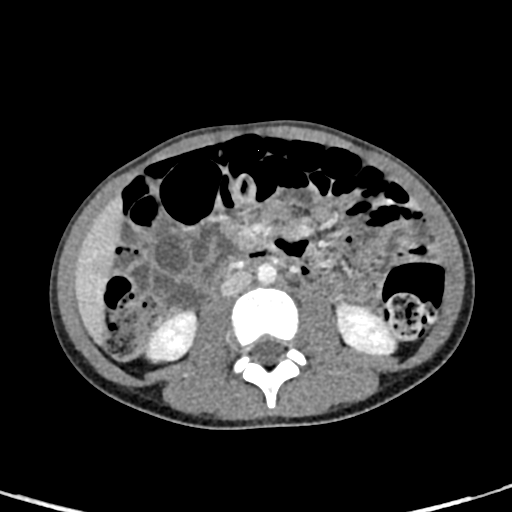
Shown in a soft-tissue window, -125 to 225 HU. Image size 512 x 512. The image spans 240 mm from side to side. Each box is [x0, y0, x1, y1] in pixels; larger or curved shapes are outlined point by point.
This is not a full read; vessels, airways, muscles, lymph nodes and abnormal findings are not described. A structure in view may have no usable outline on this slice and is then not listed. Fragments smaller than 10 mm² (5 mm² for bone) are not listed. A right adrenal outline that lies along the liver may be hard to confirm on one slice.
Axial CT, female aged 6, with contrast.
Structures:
Liver: outline 113,196 119,197 118,227 104,281 102,340 100,344 97,344 88,334 78,312 74,292 74,274 84,237 96,216; 8.4 cm². Large intestine: outline 117,272 126,275 140,291 153,291 169,306 182,308 159,323 149,334 142,353 125,363 115,361 102,348 106,281 111,274; outline 236,156 269,163 277,176 277,188 274,194 263,203 237,215 228,215 218,204 218,188 226,164; outline 265,136 295,138 347,148 358,154 362,158 363,164 355,174 339,178 331,178 320,169 303,171 286,157 269,152 264,140; outline 405,260 440,261 447,268 445,294 437,321 424,336 412,341 399,340 381,317 379,310 379,290 386,271 392,264; 30.7 cm². Small intestine at outline 243,132 260,135 267,152 284,158 305,173 319,170 330,179 343,179 355,176 365,162 378,167 398,181 422,209 437,234 443,259 418,257 390,263 379,281 374,310 356,303 334,305 316,289 286,281 268,262 227,275 197,311 168,302 155,289 141,288 125,271 110,272 120,228 120,195 124,185 154,160 with a hole 237,154 269,161 278,173 279,187 266,203 240,216 229,217 219,210 215,195 223,166; 77.7 cm². The right kidney is at outline 192,310 195,313 197,323 195,336 190,347 176,359 157,363 149,361 145,356 145,351 155,330 170,318 182,312; 4.1 cm². Left kidney: outline 342,305 360,306 377,316 391,332 396,343 395,350 390,355 382,356 357,351 350,347 342,338 337,324 336,310; 4.8 cm². Bones: outline 258,288 282,291 293,302 297,312 297,326 290,339 285,340 269,333 263,333 248,344 242,345 239,341 232,319 234,306 244,294; outline 291,349 299,352 304,357 305,363 301,365 295,361 294,362 299,372 297,375 282,382 275,394 275,404 271,408 267,404 266,395 262,389 253,382 246,380 243,377 243,371 237,372 234,367 237,361 245,356 251,363 258,364 266,372 270,373 281,361 289,358 287,353. Skin surface: outline 276,121 318,124 367,142 401,160 438,193 461,228 473,265 473,306 457,347 435,372 401,395 353,417 315,425 255,429 191,427 144,413 103,393 80,374 65,354 50,313 52,263 73,214 104,179 172,138 211,127 245,127.